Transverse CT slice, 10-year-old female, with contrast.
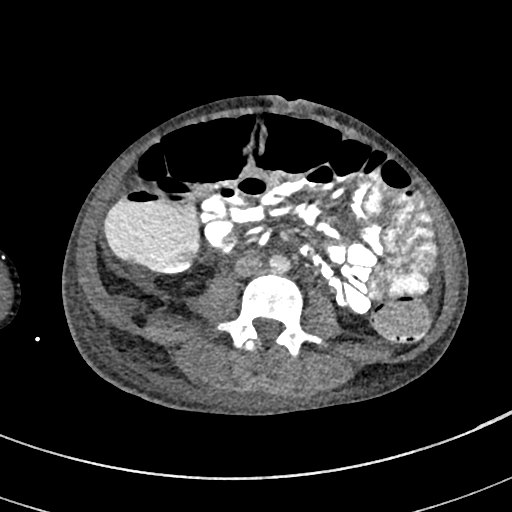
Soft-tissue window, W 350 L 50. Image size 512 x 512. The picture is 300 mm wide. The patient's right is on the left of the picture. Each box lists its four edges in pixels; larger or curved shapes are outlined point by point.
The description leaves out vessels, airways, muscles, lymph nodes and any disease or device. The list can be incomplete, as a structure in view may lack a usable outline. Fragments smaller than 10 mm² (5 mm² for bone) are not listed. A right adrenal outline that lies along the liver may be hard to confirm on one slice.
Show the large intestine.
Outline (265, 110) (320, 120) (334, 127) (343, 137) (328, 160) (304, 173) (257, 167) (251, 149) (241, 175) (236, 179) (216, 181) (212, 192) (195, 205) (200, 228) (199, 251) (195, 261) (179, 272) (157, 273) (121, 258) (112, 250) (105, 231) (106, 214) (127, 192) (138, 159) (151, 144) (182, 126) (229, 114) (255, 112) (257, 125); left=370, top=294, right=432, bottom=342.
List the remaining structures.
- Liver: left=101, top=241, right=110, bottom=257
- Right kidney: left=181, top=281, right=193, bottom=290
- Small intestine: outline (348, 137) (374, 145) (395, 157) (423, 194) (437, 238) (437, 264) (424, 295) (397, 293) (376, 301) (366, 313) (352, 312) (338, 305) (335, 300) (337, 291) (326, 283) (314, 263) (298, 253) (302, 244) (317, 232) (296, 215) (278, 217) (265, 245) (260, 245) (259, 235) (255, 234) (240, 240) (231, 253) (223, 254) (205, 242) (197, 207) (212, 195) (216, 183) (238, 180) (250, 160) (263, 171) (307, 174) (326, 164) (339, 144) with a hole (349, 188) (353, 190) (350, 206) (358, 225) (357, 237) (340, 233) (318, 217) (345, 199) (344, 192)
- Bones: outline (268, 275) (285, 278) (295, 285) (301, 297) (299, 326) (307, 335) (317, 337) (319, 342) (303, 340) (294, 355) (286, 346) (276, 341) (286, 328) (285, 324) (272, 317) (260, 315) (251, 321) (256, 337) (248, 338) (240, 346) (235, 344) (227, 329) (219, 328) (221, 324) (232, 322) (239, 317) (244, 292) (248, 285) (253, 280); left=246, top=341, right=252, bottom=349
- Skin surface: left=1, top=252, right=20, bottom=327; outline (254, 95) (314, 102) (366, 124) (430, 182) (457, 226) (465, 249) (468, 273) (467, 298) (461, 320) (440, 358) (422, 375) (391, 393) (356, 403) (269, 416) (181, 411) (114, 386) (89, 366) (74, 343) (64, 312) (62, 270) (72, 228) (97, 180) (128, 147) (181, 114) (217, 100)